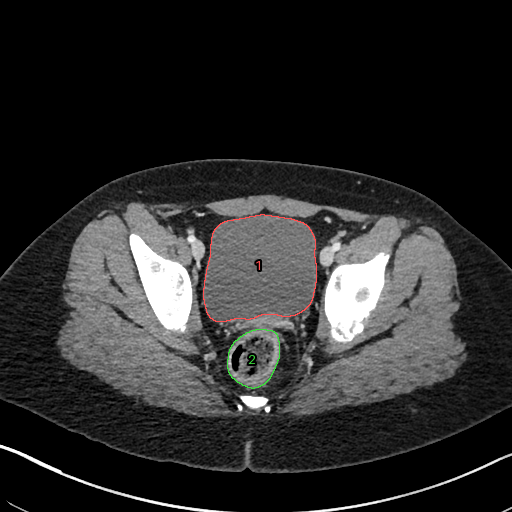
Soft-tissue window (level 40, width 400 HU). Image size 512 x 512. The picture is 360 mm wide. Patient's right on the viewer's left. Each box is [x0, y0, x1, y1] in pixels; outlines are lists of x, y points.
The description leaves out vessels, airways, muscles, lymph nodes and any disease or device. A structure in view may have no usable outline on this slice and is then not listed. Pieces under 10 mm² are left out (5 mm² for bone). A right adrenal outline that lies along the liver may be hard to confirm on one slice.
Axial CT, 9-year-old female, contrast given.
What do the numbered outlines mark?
1: bladder
2: rectum
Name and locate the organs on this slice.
- Bladder: outline 260,214 291,218 303,222 311,230 315,239 316,263 312,300 295,315 262,314 250,319 215,321 207,314 203,299 212,233 224,221
- Rectum: outline 255,329 272,330 277,334 279,358 270,378 264,384 251,388 242,385 231,377 227,368 227,359 233,342 246,332
- Bone: outline 132,234 139,236 159,256 177,262 187,272 192,290 192,301 183,331 179,328 165,327 155,314 145,293 130,247 129,240; outline 242,396 261,397 267,400 263,405 260,405 258,407 252,407 242,400; outline 382,252 388,255 388,258 384,268 384,283 375,306 360,322 363,325 360,332 350,340 338,341 332,335 332,326 325,313 325,293 331,275 341,265 365,263
- Body surface (skin): outline 218,158 313,164 382,178 426,196 485,243 511,267 511,408 444,441 391,459 333,471 264,475 252,471 203,471 177,463 132,457 1,401 1,273 57,219 105,184 149,168